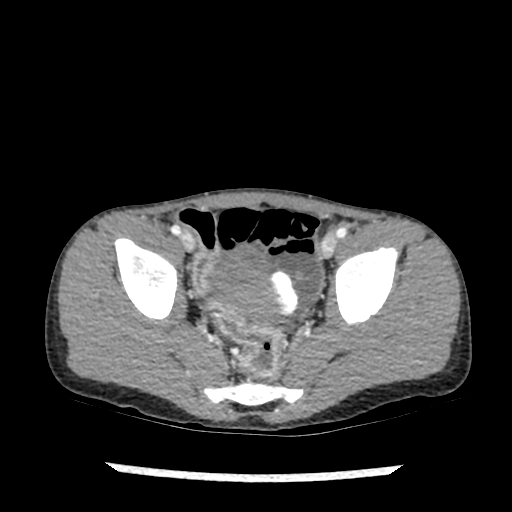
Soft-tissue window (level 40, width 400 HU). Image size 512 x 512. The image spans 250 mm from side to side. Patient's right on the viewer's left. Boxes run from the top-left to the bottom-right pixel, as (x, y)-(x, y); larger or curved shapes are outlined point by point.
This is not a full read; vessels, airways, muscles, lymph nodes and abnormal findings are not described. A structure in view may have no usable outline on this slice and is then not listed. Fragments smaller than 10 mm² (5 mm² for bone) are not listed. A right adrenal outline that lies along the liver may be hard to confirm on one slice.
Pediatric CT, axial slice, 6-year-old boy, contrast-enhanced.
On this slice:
| Label | Position |
|---|---|
| Large intestine | outline (184, 206) (195, 206) (208, 210) (215, 217) (217, 255) (209, 268) (209, 291) (216, 300) (240, 315) (247, 324) (255, 325) (251, 336) (245, 341) (235, 341) (224, 333) (207, 312) (205, 300) (193, 287) (191, 269) (194, 254) (198, 248) (198, 240) (188, 228) (177, 223) (174, 216) (175, 211); 7.9 cm² |
| Urinary bladder | outline (224, 259) (234, 259) (247, 263) (257, 268) (263, 274) (269, 284) (275, 305) (272, 313) (247, 312) (224, 303) (214, 294) (211, 288) (212, 268) (218, 261); 6.3 cm² |
| Small intestine | outline (233, 205) (285, 208) (331, 221) (320, 239) (324, 269) (321, 292) (313, 306) (298, 319) (259, 324) (246, 320) (243, 315) (271, 315) (277, 305) (270, 282) (260, 268) (234, 257) (218, 258) (218, 214) (221, 209); 20.8 cm² |
| Rectum | (237, 326)-(282, 379); 4.5 cm² |
| Bones | outline (119, 238) (129, 239) (137, 246) (157, 254) (176, 271) (174, 300) (169, 313) (164, 318) (148, 317) (129, 298) (121, 280) (118, 265) (115, 242); (204, 383)-(302, 404); outline (381, 247) (393, 248) (397, 253) (392, 286) (381, 307) (374, 314) (364, 321) (348, 323) (342, 317) (337, 303) (336, 272) (348, 259) |
| Skin surface | outline (248, 188) (298, 192) (397, 212) (418, 220) (436, 233) (455, 257) (467, 292) (471, 358) (462, 382) (443, 395) (399, 401) (346, 421) (260, 433) (164, 421) (84, 397) (64, 387) (48, 362) (45, 318) (54, 268) (73, 234) (88, 220) (112, 208) |